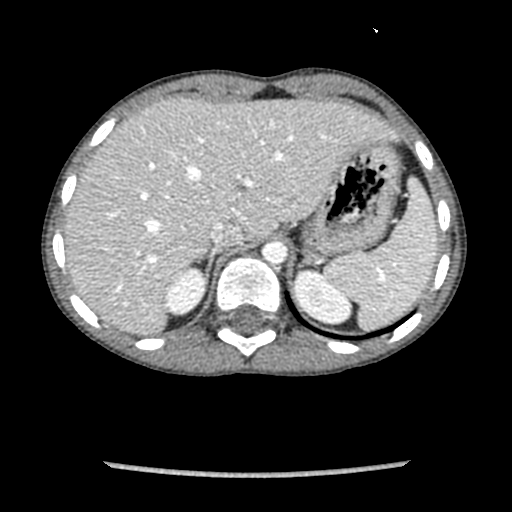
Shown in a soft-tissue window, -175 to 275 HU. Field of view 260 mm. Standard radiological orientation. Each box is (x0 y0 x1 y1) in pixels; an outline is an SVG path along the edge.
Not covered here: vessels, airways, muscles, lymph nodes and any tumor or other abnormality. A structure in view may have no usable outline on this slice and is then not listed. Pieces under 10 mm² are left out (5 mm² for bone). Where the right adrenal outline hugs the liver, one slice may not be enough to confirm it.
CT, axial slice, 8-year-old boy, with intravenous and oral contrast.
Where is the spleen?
Outline M411 176L421 185L433 212L436 247L432 270L423 290L406 311L376 329L361 330L360 304L333 283L324 269L335 258L372 252L392 238V232L408 209Z.
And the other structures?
Liver: outline M180 94H219L252 99L346 97L381 115L402 138L399 142L372 143L343 158L335 166L319 202L298 221L259 237L214 249L186 268L169 284L163 295V329L153 335L135 336L104 322L76 291L68 270L65 221L82 172L111 132L150 102Z
Right kidney: (165 269 204 314)
Right adrenal gland: (201 253 213 274)
Spinal canal: (233 305 262 333)
Left kidney: (295 270 349 323)
Stomach: outline M376 145L394 147L401 159L399 189L383 236L368 247L330 256L315 253L298 234V224L322 203L337 166L352 154Z
Left adrenal gland: (298 252 316 266)
Skeleton: (52 234 65 268); (61 175 76 203); outline M73 295H76L83 301L96 316V322L99 326L98 327L88 323L76 311L70 299V297Z; (90 118 114 145); (136 338 163 350); outline M238 258L254 259L257 263L262 262L271 270L279 286V304L274 311L264 310L246 302L230 309H223L219 306L217 299L218 282L226 267Z; outline M226 328H228L231 332L244 338L253 337L268 330L273 331L275 333V337L270 342L258 346L250 354L246 355L235 345L228 343L219 337L218 332Z; (329 343 357 354); (390 313 421 342); (415 142 432 169); (434 255 449 288); (437 200 450 230)
Outer skin contour: outline M301 68L340 70L376 85L414 120L441 159L461 207L466 257L457 289L440 317L414 341L379 361L313 376L166 373L129 361L81 332L61 311L50 292L42 263L41 238L56 180L84 134L120 99L165 76L195 70L272 75Z